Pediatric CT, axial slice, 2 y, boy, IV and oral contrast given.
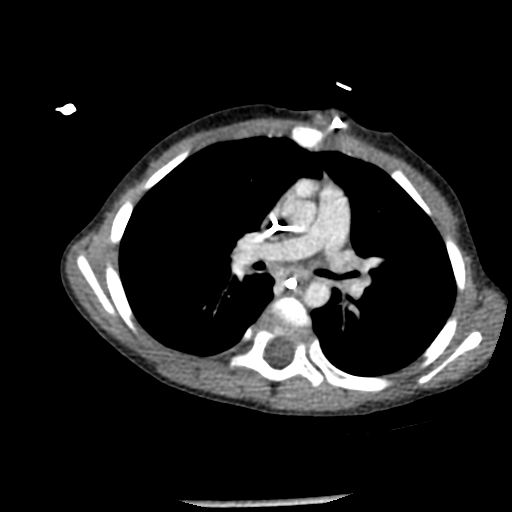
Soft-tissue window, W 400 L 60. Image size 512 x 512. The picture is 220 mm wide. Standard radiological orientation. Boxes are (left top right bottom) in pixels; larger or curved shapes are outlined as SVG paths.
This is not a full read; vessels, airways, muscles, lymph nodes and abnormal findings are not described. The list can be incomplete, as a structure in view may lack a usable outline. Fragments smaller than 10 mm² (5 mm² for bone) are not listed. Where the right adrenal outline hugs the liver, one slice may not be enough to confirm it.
Structures:
Spinal canal at (262 336 294 369). Right lung: outline M249 138L289 140L291 179L259 226L244 231L235 240L228 255L229 275L215 300L211 319H214L222 300L231 297L230 289L240 290L233 283L234 279L242 284L247 276L268 275L273 281L271 298L241 336L225 349L207 355L176 349L157 339L139 321L128 300L120 273V247L126 227L140 201L183 162L215 144Z. The left lung is at outline M301 150L338 152L383 171L423 211L445 247L455 282L451 310L429 344L414 359L393 371L356 375L337 367L324 353L314 330L312 312L326 305L334 291L339 294L336 305L341 313V329L345 327L347 312L358 321L361 312L357 303L372 284L371 271L387 260L380 255H361L356 251L352 244L349 196L324 169L319 177L302 175Z. The esophagus is at (280 273 303 294). Bones: outline M80 256H83L89 265L99 287L111 305L113 313H110L105 309L93 288L82 273L77 261Z; outline M109 267L116 273L121 284L130 310L129 320L131 322L132 328L128 325L119 313L110 294L106 278V271Z; (110 202 131 242); outline M185 152L187 153L180 162L155 183L149 187H145L147 181L159 169Z; outline M261 331L272 334V337L268 339L262 352V358L271 368L274 370H282L288 366L293 361L298 346L302 344L304 346L306 359L322 376V380L319 384L315 386L313 385L310 380L299 373L277 380L267 378L250 367L236 364L233 365L232 361L235 358L243 356L251 350L257 334Z; (245 329 251 338); (274 298 307 325); (293 127 321 146); outline M316 340L324 358L336 369L352 376L380 379L385 381L386 385L378 390L367 391L350 389L330 383L327 380L321 368L313 361L310 356V346Z; outline M396 171H399L411 184L429 209V213L392 176V174Z; outline M473 332H478L481 336L479 343L475 347L466 350L456 356L437 371L427 381L420 382L419 380L422 377L426 376L446 361L465 339Z; outline M452 320L455 321V329L448 344L435 359L425 365L424 364L428 358L426 355L427 350L447 323Z; (447 241 465 288). The skin surface is at outline M254 104L343 112L398 138L447 182L461 205L481 263L506 301L505 314L491 354L474 376L441 393L374 413L342 417L271 414L200 397L156 379L116 350L82 316L64 287L61 273L64 253L73 238L130 169L161 140L208 114Z.